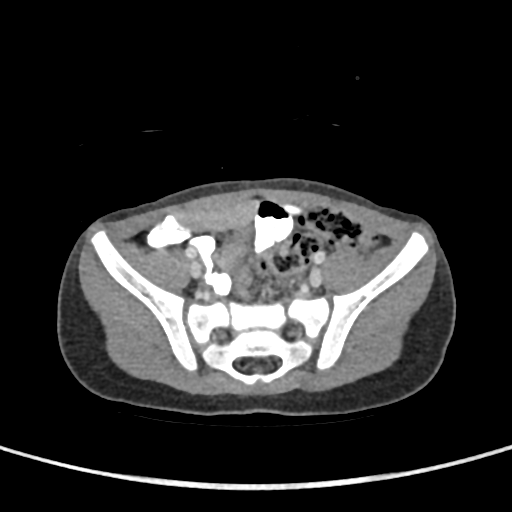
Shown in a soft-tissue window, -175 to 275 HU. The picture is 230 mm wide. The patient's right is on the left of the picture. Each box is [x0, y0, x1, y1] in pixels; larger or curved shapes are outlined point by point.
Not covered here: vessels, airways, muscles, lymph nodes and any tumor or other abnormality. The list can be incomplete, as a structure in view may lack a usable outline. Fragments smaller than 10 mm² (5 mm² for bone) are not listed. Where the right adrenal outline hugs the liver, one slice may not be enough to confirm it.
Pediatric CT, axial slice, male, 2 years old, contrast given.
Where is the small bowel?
Outline 252,199 278,200 300,208 294,215 291,231 255,257 253,280 241,291 217,297 204,282 202,261 191,245 182,243 154,249 146,242 147,233 171,213 222,208.
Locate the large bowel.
Outline 312,202 343,208 377,233 380,237 379,244 367,251 326,244 314,254 308,266 300,273 289,277 258,273 254,267 257,257 290,235 297,213.
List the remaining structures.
Bone: outline 99,231 105,233 122,258 141,276 155,286 183,299 182,322 195,359 196,367 194,369 186,368 179,361 162,325 153,312 107,270 91,240; outline 217,302 222,303 228,312 231,303 243,308 281,305 285,320 271,331 288,344 299,341 306,343 311,348 309,355 279,377 268,382 259,378 251,384 212,366 204,358 204,351 212,344 219,347 229,345 241,332 230,322 226,326 213,327 207,341 199,343 187,320 191,305 209,306 with a hole 268,354 280,356 283,363 277,371 266,376 247,376 238,373 231,366 231,362 238,356; outline 319,298 324,298 327,302 328,314 325,322 320,327 317,335 312,338 307,335 304,324 288,314 288,309 295,299 313,300; outline 414,232 423,237 427,245 426,252 410,270 366,304 351,325 338,357 329,367 319,368 320,350 334,308 333,297 351,293 372,280 392,262
Body surface (skin): outline 282,177 314,180 342,188 412,214 432,229 447,260 455,293 451,338 433,377 414,394 389,405 354,413 311,417 179,414 105,399 81,384 60,349 57,300 66,262 82,233 109,213 193,186 217,181